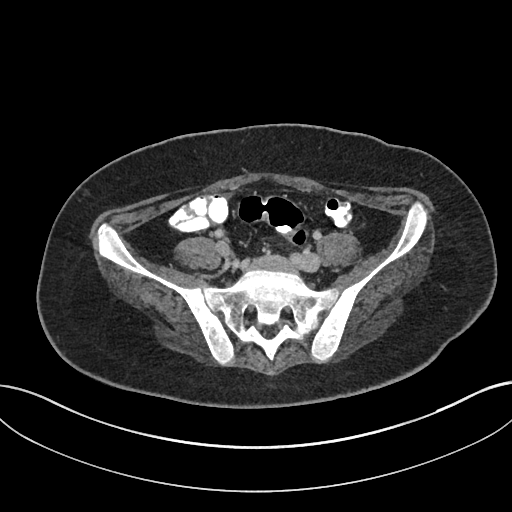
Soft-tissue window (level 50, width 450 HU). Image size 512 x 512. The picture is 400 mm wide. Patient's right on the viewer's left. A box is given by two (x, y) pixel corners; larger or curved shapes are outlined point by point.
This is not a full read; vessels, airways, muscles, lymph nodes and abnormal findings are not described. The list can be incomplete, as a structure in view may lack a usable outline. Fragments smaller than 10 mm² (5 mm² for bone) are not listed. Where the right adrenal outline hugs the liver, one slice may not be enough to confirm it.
CT, axial slice, boy, 15 years old, with contrast.
Structures:
Small bowel at (169, 194)-(228, 231); area 10.0 cm². Large bowel at outline (247, 195) (260, 195) (264, 197) (280, 195) (295, 203) (305, 215) (303, 227) (309, 235) (305, 244) (302, 247) (294, 245) (265, 221) (251, 224) (242, 222) (237, 216) (237, 205) (238, 201); (324, 197)-(352, 227); area 17.9 cm². Bone at outline (416, 204) (425, 213) (420, 236) (412, 247) (384, 265) (358, 291) (337, 347) (324, 359) (313, 355) (312, 345) (335, 305) (334, 301) (317, 312) (315, 325) (308, 331) (298, 338) (283, 340) (272, 359) (259, 344) (242, 340) (226, 323) (222, 310) (213, 311) (233, 349) (232, 356) (222, 363) (212, 354) (200, 325) (180, 293) (152, 277) (116, 263) (99, 250) (98, 230) (105, 224) (117, 234) (137, 263) (181, 288) (199, 288) (203, 294) (205, 288) (229, 288) (247, 272) (264, 270) (294, 274) (310, 290) (335, 291) (339, 298) (345, 289) (361, 281) (394, 251) (408, 213) with a hole (251, 304) (258, 309) (258, 320) (264, 323) (276, 321) (279, 310) (288, 304) (294, 312) (297, 330) (285, 325) (271, 340) (263, 338) (253, 326) (245, 331) (242, 310). Body surface (skin) at outline (264, 124) (309, 124) (366, 134) (390, 144) (421, 150) (453, 171) (481, 207) (493, 243) (495, 287) (483, 312) (428, 365) (412, 375) (367, 393) (308, 405) (267, 409) (194, 405) (117, 389) (71, 367) (46, 336) (36, 301) (46, 243) (54, 221) (70, 195) (106, 164) (145, 146) (185, 134).